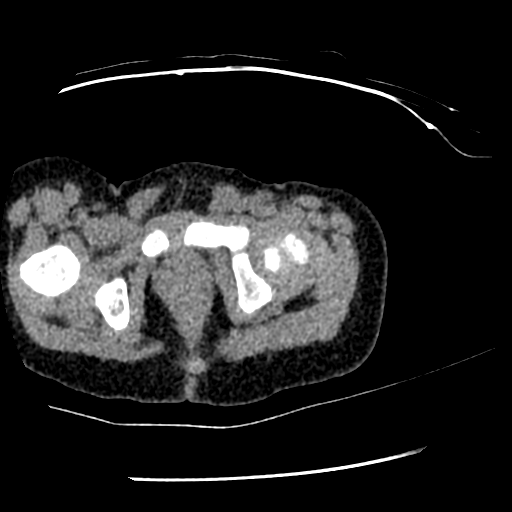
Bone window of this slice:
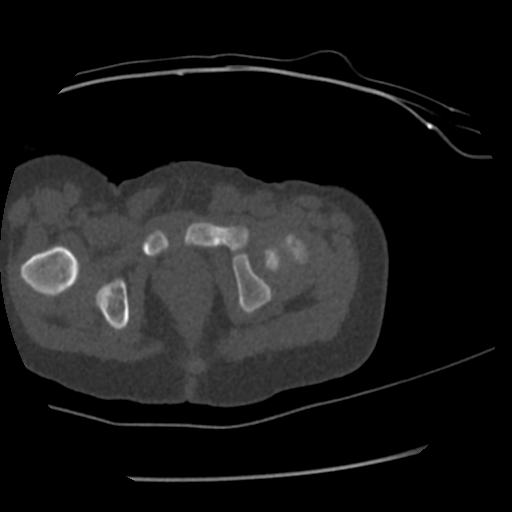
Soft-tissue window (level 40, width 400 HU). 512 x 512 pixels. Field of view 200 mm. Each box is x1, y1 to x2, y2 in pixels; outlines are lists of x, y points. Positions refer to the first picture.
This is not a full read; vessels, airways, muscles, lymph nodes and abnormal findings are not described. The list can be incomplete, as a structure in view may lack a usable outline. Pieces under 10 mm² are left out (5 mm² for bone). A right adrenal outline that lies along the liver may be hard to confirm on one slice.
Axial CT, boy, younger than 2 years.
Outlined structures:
[{"structure": "upper right femur", "location": ["outline [52, 246, 67, 248, 77, 261, 78, 271, 73, 283, 65, 290, 56, 295, 46, 295, 32, 288, 21, 278, 20, 268, 30, 256]"]},
{"structure": "gonads", "location": ["outline [157, 185, 161, 186, 163, 190, 159, 197, 140, 216, 132, 216, 126, 208, 126, 202, 128, 198, 142, 189]", "outline [220, 182, 231, 184, 238, 189, 240, 194, 236, 203, 226, 211, 211, 208, 214, 188]"]},
{"structure": "prostate gland", "location": ["outline [174, 258, 187, 258, 193, 261, 197, 268, 198, 280, 193, 289, 187, 293, 176, 297, 169, 297, 161, 293, 158, 287, 157, 276, 160, 268, 165, 263]"]},
{"structure": "rectum", "location": ["outline [194, 292, 204, 294, 208, 298, 207, 312, 204, 319, 200, 323, 191, 327, 187, 327, 180, 323, 176, 318, 176, 303, 178, 299, 182, 296]"]},
{"structure": "head of the left femur", "location": ["outline [290, 233, 296, 234, 304, 243, 308, 251, 308, 261, 306, 263, 298, 263, 289, 255, 285, 254, 279, 263, 277, 271, 272, 271, 265, 264, 263, 252, 268, 248, 278, 246, 282, 240]"]},
{"structure": "remaining bones", "location": ["outline [117, 278, 123, 280, 125, 283, 130, 313, 126, 326, 116, 330, 106, 321, 100, 309, 96, 305, 95, 295, 104, 284, 112, 282]", "x1=142 y1=230 x2=168 y2=256", "outline [200, 221, 210, 222, 221, 226, 244, 227, 248, 231, 247, 242, 243, 247, 235, 251, 232, 251, 226, 245, 210, 247, 186, 244, 184, 242, 186, 229, 192, 223]", "outline [238, 253, 244, 253, 247, 255, 253, 272, 270, 287, 272, 292, 271, 298, 268, 301, 249, 313, 244, 311, 238, 303, 237, 282, 232, 266, 232, 259]"]},
{"structure": "body surface (skin)", "location": ["outline [46, 156, 78, 160, 118, 180, 133, 180, 178, 162, 203, 162, 232, 168, 261, 180, 309, 182, 352, 194, 377, 219, 387, 250, 383, 315, 369, 354, 354, 369, 338, 377, 231, 407, 108, 399, 82, 393, 41, 375, 24, 359, 8, 318, 1, 309, 5, 304, 0, 240, 5, 208, 1, 204, 15, 176, 27, 163]"]}]